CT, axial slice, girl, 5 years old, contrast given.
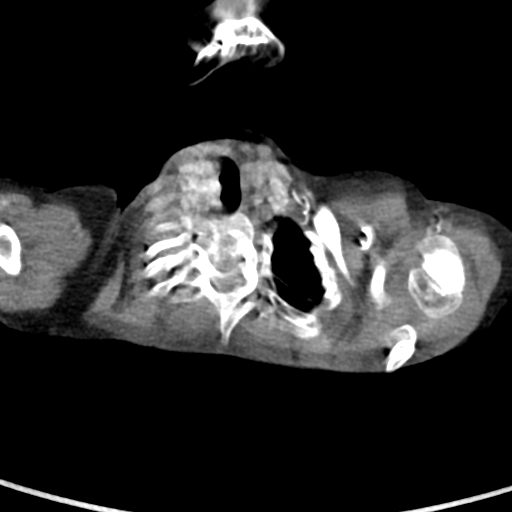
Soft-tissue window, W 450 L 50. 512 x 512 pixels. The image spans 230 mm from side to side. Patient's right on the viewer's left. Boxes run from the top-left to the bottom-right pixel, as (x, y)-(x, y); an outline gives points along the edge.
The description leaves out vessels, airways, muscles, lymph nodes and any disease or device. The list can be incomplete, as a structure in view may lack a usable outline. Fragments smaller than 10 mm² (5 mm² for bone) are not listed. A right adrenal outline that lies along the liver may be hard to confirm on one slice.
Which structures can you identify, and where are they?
| Structure | Location |
|---|---|
| Right lung | (220, 166)-(239, 203) |
| Left lung | (272, 230)-(319, 295) |
| Bones | (0, 225)-(20, 274); outline (236, 214) (243, 215) (251, 224) (252, 244) (257, 255) (263, 251) (269, 254) (269, 274) (259, 275) (253, 290) (235, 305) (238, 309) (247, 302) (253, 303) (235, 323) (227, 342) (223, 343) (220, 341) (219, 310) (206, 296) (196, 297) (201, 291) (198, 286) (182, 281) (173, 285) (165, 295) (151, 293) (159, 283) (171, 279) (187, 266) (191, 261) (189, 258) (152, 275) (148, 275) (146, 269) (158, 258) (184, 250) (191, 243) (205, 250) (209, 240) (213, 239) (213, 232) (204, 223) (215, 220) (218, 226) (227, 225); (146, 232)-(189, 256); (157, 223)-(176, 230); (182, 216)-(192, 229); outline (250, 5) (252, 6) (250, 14) (258, 20) (274, 38) (270, 38) (266, 42) (260, 42) (257, 44) (237, 43) (231, 54) (222, 55) (222, 50) (219, 48) (214, 53) (203, 54) (199, 58) (201, 50) (207, 47) (214, 40) (215, 30) (225, 18) (223, 13) (229, 13) (235, 19) (241, 19) (250, 11); (262, 234)-(271, 251); (285, 314)-(318, 337); outline (321, 208) (326, 208) (332, 214) (337, 224) (341, 255) (347, 271) (346, 275) (338, 266) (332, 252) (325, 246) (323, 248) (325, 259) (328, 266) (333, 270) (337, 291) (340, 295) (338, 303) (333, 307) (330, 307) (331, 302) (325, 296) (326, 287) (323, 284) (322, 272) (317, 266) (314, 254) (311, 250) (313, 243) (306, 234) (307, 231) (314, 233) (316, 231) (314, 218); (371, 263)-(385, 304); (387, 325)-(416, 369); outline (441, 237) (450, 240) (461, 261) (464, 276) (464, 283) (460, 292) (462, 300) (453, 311) (444, 315) (437, 317) (421, 316) (415, 309) (415, 304) (408, 293) (410, 272) (422, 266) (425, 253) (430, 253) (434, 249) (444, 246) |
| Skin surface | outline (219, 127) (240, 127) (258, 132) (319, 171) (377, 168) (395, 172) (432, 196) (481, 209) (509, 223) (510, 305) (476, 343) (438, 368) (405, 378) (350, 377) (320, 382) (304, 381) (281, 371) (230, 359) (182, 357) (131, 347) (69, 347) (29, 339) (1, 328) (1, 177) (42, 186) (97, 183) (127, 195) (139, 189) (187, 141); outline (211, 0) (281, 1) (290, 21) (290, 35) (280, 58) (268, 69) (248, 76) (203, 72) (196, 62) (188, 32) (202, 2) |